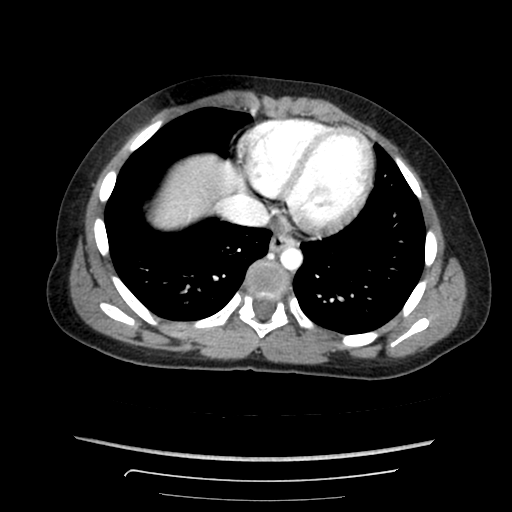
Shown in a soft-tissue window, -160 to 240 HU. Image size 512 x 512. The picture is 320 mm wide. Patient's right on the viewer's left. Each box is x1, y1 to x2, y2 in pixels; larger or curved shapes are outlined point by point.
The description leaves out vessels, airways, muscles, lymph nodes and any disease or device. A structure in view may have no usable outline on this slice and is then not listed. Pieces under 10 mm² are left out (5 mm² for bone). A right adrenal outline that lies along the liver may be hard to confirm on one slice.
Axial CT image, girl aged 10, IV and oral contrast given.
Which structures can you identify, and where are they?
Right lung: outline [205, 108, 243, 114, 246, 121, 229, 136, 222, 152, 199, 147, 180, 153, 162, 165, 149, 166, 141, 174, 138, 185, 136, 203, 139, 218, 149, 231, 160, 236, 174, 237, 204, 225, 226, 224, 265, 230, 269, 238, 265, 252, 248, 264, 241, 282, 220, 308, 202, 317, 175, 319, 151, 309, 120, 276, 110, 249, 106, 208, 120, 173, 131, 156, 174, 120] with a hole [223, 272, 226, 274, 223, 280, 211, 280, 214, 273] with a hole [187, 282, 198, 284, 202, 290, 178, 296, 176, 291]
Liver: outline [203, 154, 218, 156, 229, 161, 242, 189, 223, 195, 214, 202, 208, 213, 200, 217, 173, 227, 157, 227, 152, 222, 152, 215, 171, 173, 185, 160]
Heart: outline [283, 117, 304, 117, 341, 124, 362, 133, 371, 145, 374, 167, 369, 193, 358, 213, 334, 233, 319, 238, 306, 238, 294, 233, 242, 181, 236, 162, 240, 137, 254, 124]
Vertebral canal: x1=254 y1=298 x2=274 y2=319
Esophagus: x1=270 y1=235 x2=290 y2=252
Left lung: outline [379, 149, 397, 167, 419, 206, 424, 228, 423, 263, 417, 281, 394, 315, 372, 329, 346, 333, 321, 325, 305, 313, 294, 290, 294, 280, 304, 264, 302, 245, 336, 235, 363, 210, 376, 182] with a hole [336, 294, 345, 301, 325, 304, 322, 301]
Bone: x1=94 y1=219 x2=107 y2=254; x1=99 y1=172 x2=115 y2=200; outline [103, 303, 116, 307, 130, 317, 134, 321, 133, 324, 130, 325, 109, 316, 100, 306]; outline [115, 277, 148, 311, 155, 323, 150, 323, 146, 321, 127, 304, 114, 284, 113, 278]; outline [158, 121, 160, 122, 160, 124, 157, 129, 139, 146, 132, 150, 130, 149, 131, 143, 138, 135, 146, 128]; outline [236, 294, 239, 295, 240, 301, 222, 324, 203, 328, 196, 327, 195, 325, 197, 322, 216, 314, 225, 307]; outline [246, 296, 251, 298, 251, 305, 254, 313, 253, 317, 251, 318, 252, 320, 259, 324, 270, 323, 278, 304, 281, 303, 283, 305, 287, 321, 283, 325, 268, 331, 262, 337, 260, 337, 249, 324, 240, 318, 239, 311, 244, 304, 244, 299]; outline [293, 298, 295, 298, 297, 301, 299, 309, 311, 323, 311, 326, 306, 327, 299, 323, 290, 308, 290, 302]; x1=343 y1=333 x2=376 y2=346; outline [424, 317, 429, 322, 427, 327, 421, 331, 408, 336, 395, 345, 391, 345, 392, 342, 403, 335, 419, 319]; outline [397, 159, 401, 161, 415, 178, 420, 188, 420, 196, 418, 196, 413, 191, 406, 180, 397, 163]; outline [421, 282, 425, 283, 422, 296, 415, 307, 407, 315, 404, 315, 403, 309, 406, 302, 416, 286]; x1=425 y1=232 x2=436 y2=264
Body surface (skin): outline [215, 74, 301, 80, 342, 88, 376, 103, 417, 132, 454, 176, 485, 248, 491, 278, 491, 300, 480, 329, 461, 345, 416, 371, 373, 380, 248, 370, 150, 367, 106, 355, 63, 331, 50, 312, 46, 289, 56, 254, 60, 205, 78, 166, 97, 140, 137, 103, 178, 82]